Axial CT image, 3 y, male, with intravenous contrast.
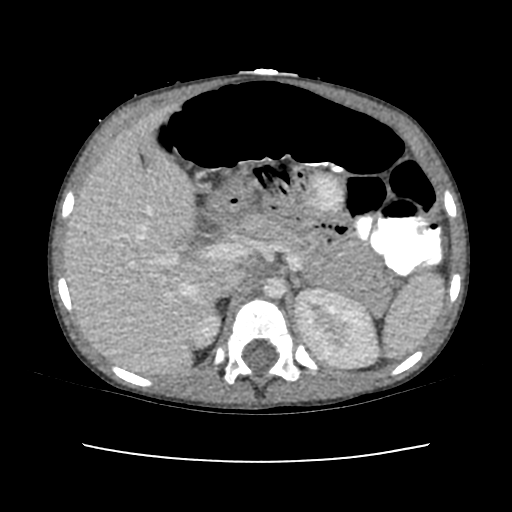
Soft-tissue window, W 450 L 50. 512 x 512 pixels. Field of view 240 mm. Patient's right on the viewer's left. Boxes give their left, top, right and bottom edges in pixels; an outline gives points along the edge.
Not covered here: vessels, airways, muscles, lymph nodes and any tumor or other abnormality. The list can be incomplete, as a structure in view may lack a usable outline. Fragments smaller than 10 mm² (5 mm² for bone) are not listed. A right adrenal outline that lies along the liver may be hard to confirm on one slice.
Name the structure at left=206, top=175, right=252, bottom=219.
Stomach.
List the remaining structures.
Liver: outline (173, 102) (179, 103) (152, 128) (145, 146) (150, 152) (176, 163) (191, 179) (195, 197) (189, 239) (192, 254) (201, 260) (239, 265) (243, 272) (238, 287) (227, 296) (217, 296) (213, 306) (192, 323) (187, 337) (192, 365) (176, 373) (141, 374) (107, 359) (84, 336) (68, 288) (64, 243) (78, 194) (98, 156) (123, 129)
Large intestine: outline (252, 78) (298, 84) (378, 116) (392, 124) (405, 138) (406, 154) (384, 173) (373, 175) (336, 174) (326, 167) (287, 159) (251, 163) (227, 172) (204, 172) (186, 167) (148, 147) (152, 131) (194, 93); outline (389, 198) (408, 199) (424, 215) (429, 215) (437, 208) (441, 209) (444, 215) (446, 258) (440, 269) (422, 269) (400, 277) (386, 267) (383, 259) (365, 241) (356, 236) (356, 219) (376, 213)
Right kidney: left=190, top=310, right=221, bottom=349
Duodenum: left=194, top=206, right=225, bottom=238
Pancreas: outline (245, 215) (263, 215) (286, 227) (306, 244) (310, 252) (310, 258) (308, 260) (303, 259) (280, 243) (259, 239) (243, 232) (238, 227) (238, 222)
Spinal canal: left=243, top=339, right=277, bottom=372
Small intestine: outline (409, 155) (417, 159) (432, 181) (437, 192) (437, 204) (425, 213) (409, 197) (390, 196) (376, 211) (357, 215) (353, 220) (355, 238) (381, 259) (388, 272) (403, 280) (383, 315) (376, 319) (357, 299) (333, 288) (306, 282) (304, 275) (312, 259) (312, 250) (296, 231) (260, 208) (244, 169) (265, 162) (287, 161) (299, 166) (323, 168) (337, 176) (376, 177) (384, 175)
Left kidney: outline (308, 287) (333, 290) (365, 307) (373, 323) (379, 349) (374, 363) (354, 369) (333, 368) (313, 354) (300, 336) (294, 318) (296, 295)
Spleen: outline (420, 272) (435, 272) (442, 276) (444, 300) (441, 312) (431, 329) (410, 354) (396, 359) (391, 358) (385, 355) (381, 348) (382, 323) (404, 283) (410, 276)
Bones: left=58, top=278, right=71, bottom=309; left=62, top=192, right=74, bottom=216; left=113, top=367, right=150, bottom=386; left=215, top=348, right=224, bottom=363; outline (256, 299) (272, 303) (283, 316) (292, 341) (292, 363) (299, 372) (294, 380) (287, 380) (280, 375) (269, 372) (278, 360) (279, 352) (268, 338) (263, 337) (254, 337) (242, 348) (241, 358) (251, 371) (250, 373) (239, 373) (232, 383) (225, 379) (226, 367) (230, 360) (228, 341) (233, 333) (236, 316) (244, 305); left=295, top=345, right=316, bottom=369; left=392, top=351, right=421, bottom=374; left=444, top=191, right=456, bottom=216; left=449, top=274, right=460, bottom=301
Skin surface: outline (258, 75) (328, 84) (371, 96) (405, 113) (426, 133) (453, 178) (467, 223) (469, 275) (457, 323) (437, 356) (412, 379) (385, 391) (338, 403) (271, 409) (219, 409) (163, 401) (119, 389) (97, 376) (78, 357) (62, 331) (52, 303) (48, 281) (48, 239) (54, 206) (64, 178) (95, 127) (131, 98) (178, 83)